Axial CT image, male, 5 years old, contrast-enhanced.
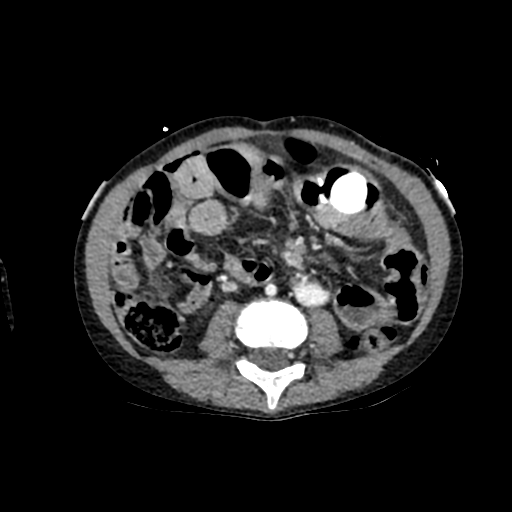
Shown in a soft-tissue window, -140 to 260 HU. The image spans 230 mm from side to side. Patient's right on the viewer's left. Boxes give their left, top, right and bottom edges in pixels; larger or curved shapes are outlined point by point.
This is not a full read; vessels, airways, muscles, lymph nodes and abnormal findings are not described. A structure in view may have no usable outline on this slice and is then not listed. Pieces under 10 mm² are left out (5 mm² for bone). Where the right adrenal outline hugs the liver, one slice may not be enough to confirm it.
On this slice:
Small bowel: outline (234, 142) (251, 145) (280, 160) (285, 179) (273, 191) (269, 207) (264, 211) (251, 204) (239, 205) (216, 192) (211, 197) (225, 209) (226, 228) (214, 234) (200, 233) (190, 227) (186, 229) (196, 253) (216, 265) (209, 274) (212, 284) (202, 302) (188, 313) (179, 309) (178, 301) (191, 289) (181, 279) (180, 268) (194, 266) (187, 259) (170, 252) (154, 271) (160, 287) (150, 286) (141, 246) (135, 239) (128, 241) (131, 246) (129, 262) (140, 275) (141, 283) (135, 289) (117, 285) (110, 270) (112, 249) (125, 205) (135, 189) (162, 164) (198, 149); left=223, top=254, right=273, bottom=285; outline (337, 164) (356, 167) (375, 180) (381, 189) (387, 215) (405, 228) (420, 253) (416, 268) (420, 309) (417, 318) (409, 325) (378, 321) (362, 329) (351, 329) (334, 310) (334, 297) (344, 284) (358, 284) (382, 297) (387, 275) (381, 263) (385, 251) (383, 239) (356, 240) (327, 229) (316, 223) (294, 197) (295, 175) (316, 174)
Large bowel: outline (114, 289) (133, 293) (148, 291) (164, 301) (176, 313) (179, 320) (179, 331) (182, 336) (180, 346) (175, 351) (159, 353) (134, 340) (123, 328) (114, 311) (112, 304) (112, 291); left=282, top=137, right=318, bottom=165; left=345, top=324, right=397, bottom=352; left=417, top=260, right=429, bottom=301
Kidneys: left=201, top=301, right=215, bottom=316; left=292, top=282, right=329, bottom=307
Bone: outline (271, 301) (292, 306) (303, 316) (307, 332) (304, 339) (296, 346) (291, 348) (273, 345) (252, 347) (246, 345) (237, 336) (237, 321) (242, 310) (255, 302); outline (242, 359) (255, 364) (260, 369) (268, 372) (276, 372) (297, 363) (304, 365) (304, 371) (301, 377) (293, 379) (281, 391) (275, 407) (271, 409) (268, 406) (268, 397) (265, 391) (256, 383) (244, 377) (238, 369) (236, 363)
Body surface (skin): outline (219, 116) (260, 119) (312, 116) (327, 119) (359, 133) (372, 144) (409, 159) (429, 177) (457, 221) (462, 247) (461, 287) (445, 334) (430, 355) (409, 374) (381, 390) (351, 401) (288, 419) (262, 420) (223, 415) (152, 395) (122, 378) (99, 354) (84, 326) (74, 285) (76, 241) (92, 196) (121, 166) (161, 138) (195, 122)